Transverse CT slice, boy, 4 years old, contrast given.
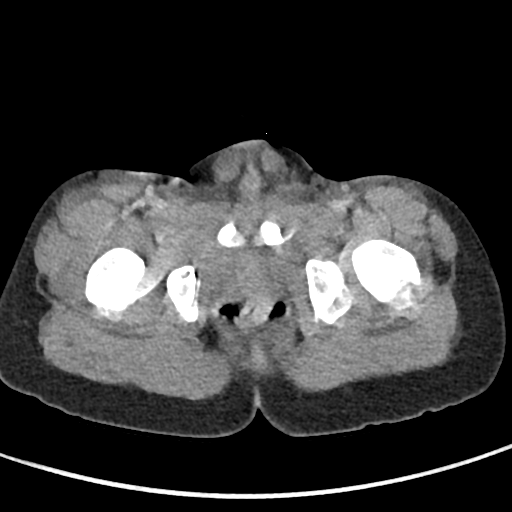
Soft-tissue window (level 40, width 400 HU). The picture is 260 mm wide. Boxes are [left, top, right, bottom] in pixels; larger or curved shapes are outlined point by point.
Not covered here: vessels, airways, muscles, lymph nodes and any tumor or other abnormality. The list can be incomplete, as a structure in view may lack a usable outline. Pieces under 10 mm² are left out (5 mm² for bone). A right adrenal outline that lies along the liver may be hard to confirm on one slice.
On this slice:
- Urinary bladder: [230, 246, 273, 284]
- Rectum: outline 235,291 281,292 290,299 291,313 281,325 270,330 262,331 223,325 217,322 210,313 212,302 222,294
- Right proximal femur: outline 115,247 134,252 142,258 147,266 161,270 163,276 139,299 118,311 110,312 100,309 89,299 86,293 86,279 93,263
- Left proximal femur: outline 372,239 384,240 400,246 415,258 420,274 420,284 412,307 403,316 395,316 360,283 356,276 351,253 357,246
- Other bones: [167, 266, 197, 321]; [218, 224, 241, 246]; [260, 222, 283, 245]; [306, 260, 351, 323]
- Skin surface: outline 259,137 296,152 325,177 344,181 371,174 403,176 433,186 459,206 489,257 508,320 508,343 503,361 494,380 483,392 457,405 414,419 326,437 293,437 281,433 258,409 252,421 238,433 199,440 101,425 69,415 1,385 0,291 8,273 1,276 1,265 10,255 36,206 54,186 73,174 98,166 176,173 230,143